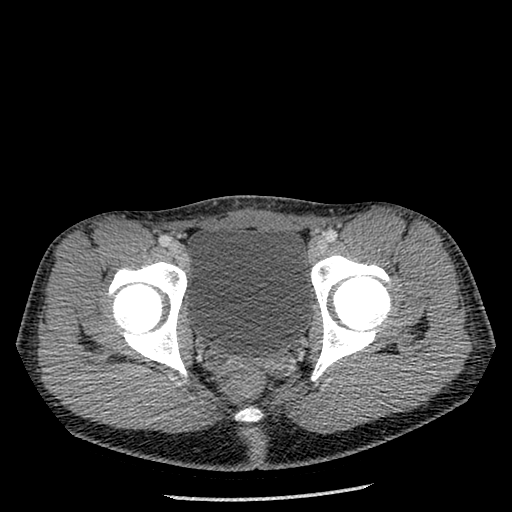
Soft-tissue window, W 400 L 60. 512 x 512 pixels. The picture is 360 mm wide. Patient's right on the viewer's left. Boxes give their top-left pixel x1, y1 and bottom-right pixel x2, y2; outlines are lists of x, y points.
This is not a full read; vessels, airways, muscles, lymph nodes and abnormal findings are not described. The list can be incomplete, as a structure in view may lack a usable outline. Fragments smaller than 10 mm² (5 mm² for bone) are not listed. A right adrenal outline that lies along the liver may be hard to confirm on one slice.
Pediatric CT, axial slice, 15 y, male.
Structures:
Right femoral head at x1=114 y1=285 x2=160 y2=332. Urinary bladder at outline [260, 228, 292, 230, 302, 239, 312, 289, 311, 318, 303, 335, 277, 355, 265, 358, 225, 355, 202, 341, 188, 316, 188, 241, 195, 233, 210, 229]. Rectum at x1=220 y1=367 x2=266 y2=403. The left femoral head is at x1=334 y1=277 x2=389 y2=329. Other bones: outline [157, 262, 176, 266, 185, 275, 185, 291, 175, 329, 184, 373, 141, 354, 127, 343, 123, 335, 126, 330, 141, 333, 159, 329, 167, 321, 170, 313, 169, 296, 154, 285, 148, 287, 125, 283, 113, 292, 109, 289, 116, 273, 120, 270, 138, 270]; x1=237 y1=409 x2=260 y2=421; outline [331, 256, 342, 256, 359, 264, 375, 265, 386, 273, 388, 279, 368, 276, 347, 277, 329, 289, 325, 305, 330, 317, 342, 328, 372, 329, 375, 335, 366, 346, 332, 362, 316, 379, 313, 379, 312, 376, 322, 350, 324, 332, 320, 304, 312, 284, 312, 269, 318, 262]. Skin surface at outline [238, 195, 279, 196, 325, 204, 387, 202, 413, 210, 440, 225, 455, 241, 471, 270, 493, 333, 491, 354, 468, 397, 438, 419, 378, 447, 318, 465, 279, 471, 217, 473, 173, 467, 104, 449, 72, 433, 39, 391, 18, 349, 18, 331, 30, 288, 50, 244, 74, 224, 105, 212, 165, 210].